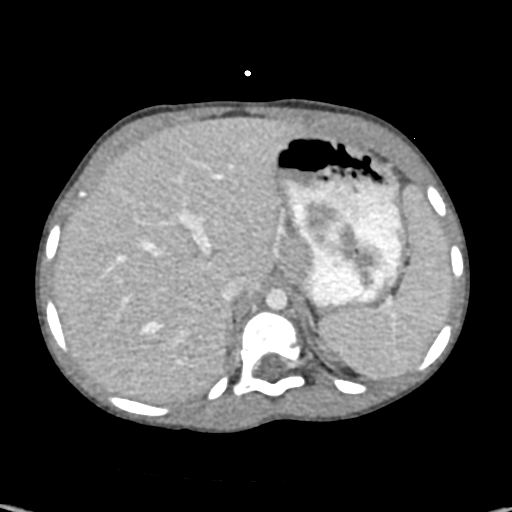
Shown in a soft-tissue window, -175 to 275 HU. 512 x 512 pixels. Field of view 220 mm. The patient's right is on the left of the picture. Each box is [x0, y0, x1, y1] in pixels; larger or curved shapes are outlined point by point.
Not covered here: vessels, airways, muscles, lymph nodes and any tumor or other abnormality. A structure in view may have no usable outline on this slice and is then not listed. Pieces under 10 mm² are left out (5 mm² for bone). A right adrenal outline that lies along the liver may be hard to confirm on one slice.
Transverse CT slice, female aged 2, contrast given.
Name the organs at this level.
Spinal canal, liver, spleen, stomach, pancreas, right adrenal gland, left adrenal gland and left kidney.
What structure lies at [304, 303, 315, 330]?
Left adrenal gland.
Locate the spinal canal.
Outline 269,354 277,356 284,362 289,369 289,372 286,375 275,382 270,382 262,379 256,374 256,369 259,364.
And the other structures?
Liver: outline 224,118 277,118 308,128 280,144 271,158 280,198 272,241 273,265 251,294 225,309 223,364 218,378 205,391 191,399 173,403 151,403 111,393 88,377 74,361 52,298 52,270 63,224 92,193 108,164 139,141 171,126
Spleen: outline 409,184 415,184 422,190 445,234 450,260 451,300 441,328 413,369 399,375 373,377 355,370 323,340 318,331 318,321 337,310 387,304 397,296 411,253 403,205 403,189
Stomach: outline 309,134 336,138 368,152 384,163 397,180 405,232 405,262 393,289 378,301 319,308 302,288 311,263 310,248 292,229 286,199 274,171 274,156 286,143
Pancreas: outline 287,237 297,237 307,247 308,261 305,273 302,277 298,277 292,273 284,260 284,243
Right adrenal gland: [226, 308, 232, 348]
Left kidney: [314, 337, 338, 362]
Bones: [46, 226, 59, 259]; [47, 302, 65, 349]; outline 114,397 128,399 158,408 165,408 167,411 161,415 146,415 129,412 115,405 111,400 111,398; [208, 377, 227, 399]; outline 262,312 281,316 291,324 295,332 295,341 290,347 298,347 299,351 295,360 276,352 269,351 263,354 254,364 251,376 271,384 287,377 299,376 303,379 303,383 299,386 289,387 277,395 269,395 258,390 237,395 234,392 234,387 242,377 243,362 240,351 244,328 254,316; [334, 379, 365, 393]; [419, 326, 450, 369]; [427, 187, 445, 215]; [451, 246, 462, 276]
Skin surface: outline 277,99 321,101 372,114 404,134 433,167 456,210 469,262 467,310 451,351 427,380 406,395 374,411 346,419 282,420 240,431 202,432 145,425 105,411 78,391 58,368 46,346 38,320 34,287 36,257 54,202 98,138 119,120 138,110 202,101